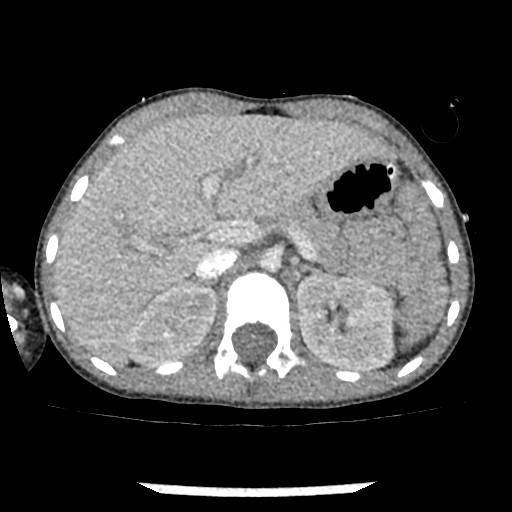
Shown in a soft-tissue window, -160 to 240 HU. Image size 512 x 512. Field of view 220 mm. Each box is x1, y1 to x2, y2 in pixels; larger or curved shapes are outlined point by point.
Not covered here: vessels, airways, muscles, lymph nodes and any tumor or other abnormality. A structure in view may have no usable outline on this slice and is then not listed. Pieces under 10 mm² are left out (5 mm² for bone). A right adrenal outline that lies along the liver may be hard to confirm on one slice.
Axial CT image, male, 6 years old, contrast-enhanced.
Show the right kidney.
Outline [186, 282, 209, 286, 215, 292, 215, 314, 205, 335, 189, 353, 171, 363, 149, 366, 137, 362, 128, 350, 128, 336, 137, 318, 160, 293].
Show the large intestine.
Outline [405, 179, 414, 183, 426, 199, 440, 237, 440, 258, 446, 273, 448, 294, 443, 315, 432, 333, 427, 330, 405, 333, 394, 317, 396, 307, 419, 287, 424, 278, 424, 270, 409, 241, 410, 231, 394, 210, 398, 188].
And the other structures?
- Liver: outline [200, 115, 271, 116, 336, 122, 367, 134, 395, 157, 370, 156, 343, 165, 324, 177, 310, 194, 268, 217, 224, 215, 189, 231, 186, 236, 191, 240, 222, 245, 207, 252, 188, 276, 163, 289, 146, 303, 127, 332, 127, 361, 109, 360, 79, 341, 60, 308, 55, 287, 55, 265, 62, 234, 72, 212, 98, 173, 127, 144, 165, 122]
- Spinal canal: x1=231 y1=322 x2=275 y2=360
- Pancreas: outline [302, 200, 308, 201, 313, 206, 327, 226, 340, 256, 341, 265, 338, 271, 330, 272, 323, 267, 309, 236, 299, 224, 282, 224, 280, 222, 278, 218, 279, 213, 288, 206]
- Left kidney: outline [315, 273, 361, 278, 377, 284, 387, 293, 392, 306, 393, 352, 384, 365, 370, 370, 341, 368, 320, 359, 309, 349, 300, 330, 298, 286, 305, 277]
- Left adrenal gland: x1=300 y1=264 x2=316 y2=272
- Stomach: outline [368, 158, 388, 160, 397, 168, 398, 183, 389, 202, 377, 211, 354, 217, 331, 219, 323, 216, 314, 199, 317, 187, 338, 170]
- Small intestine: outline [378, 216, 392, 216, 405, 226, 407, 241, 421, 269, 420, 283, 404, 295, 390, 286, 348, 273, 343, 268, 340, 249, 331, 225]
- Spleen: x1=398 y1=331 x2=427 y2=351
- Bones: x1=8 y1=316 x2=15 y2=329; x1=46 y1=235 x2=58 y2=262; x1=50 y1=303 x2=64 y2=330; x1=70 y1=176 x2=88 y2=200; x1=91 y1=357 x2=115 y2=375; x1=110 y1=135 x2=123 y2=143; x1=157 y1=362 x2=182 y2=374; outline [249, 273, 265, 274, 274, 279, 287, 297, 291, 332, 289, 348, 299, 362, 282, 377, 267, 363, 267, 358, 277, 345, 277, 334, 267, 323, 259, 320, 245, 322, 231, 335, 232, 346, 237, 355, 234, 362, 242, 366, 248, 376, 233, 371, 230, 366, 220, 378, 216, 374, 214, 359, 224, 336, 224, 324, 228, 316, 227, 294, 236, 279]; x1=336 y1=371 x2=359 y2=381; x1=398 y1=357 x2=422 y2=376; x1=422 y1=181 x2=443 y2=207; x1=447 y1=241 x2=458 y2=262; x1=447 y1=301 x2=459 y2=325
- Skin surface: outline [179, 88, 213, 88, 265, 99, 303, 94, 350, 96, 386, 112, 417, 139, 441, 173, 465, 217, 473, 258, 473, 297, 467, 320, 448, 357, 430, 377, 399, 395, 359, 405, 335, 409, 238, 409, 115, 395, 85, 379, 54, 353, 31, 357, 21, 351, 1, 307, 4, 303, 1, 273, 17, 273, 29, 267, 58, 191, 100, 133, 117, 116, 141, 100]